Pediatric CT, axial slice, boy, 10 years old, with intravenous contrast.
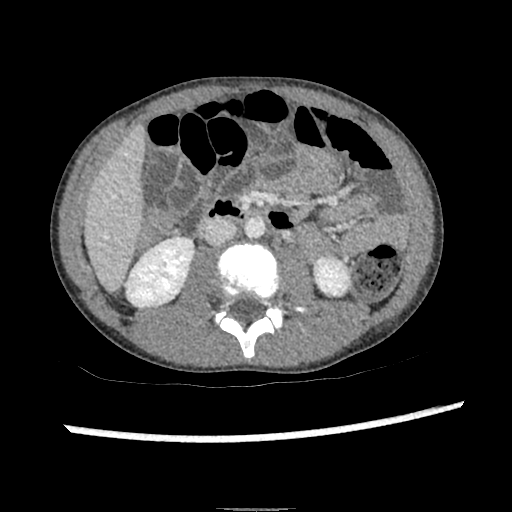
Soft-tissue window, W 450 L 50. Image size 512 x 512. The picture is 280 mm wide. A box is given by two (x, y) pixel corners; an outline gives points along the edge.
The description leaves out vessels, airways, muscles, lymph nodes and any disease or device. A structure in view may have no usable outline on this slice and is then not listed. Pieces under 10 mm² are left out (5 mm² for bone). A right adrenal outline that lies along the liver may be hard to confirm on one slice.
On this slice:
Spinal canal: outline (246, 297) (254, 298) (261, 302) (265, 306) (265, 312) (260, 318) (248, 322) (241, 322) (231, 317) (230, 309) (236, 301)
Liver: outline (139, 124) (144, 129) (139, 226) (126, 275) (116, 290) (109, 291) (98, 279) (90, 261) (84, 234) (86, 200) (100, 171)
Duodenum: outline (218, 197) (230, 199) (242, 210) (250, 208) (285, 210) (293, 218) (295, 226) (287, 230) (276, 231) (271, 229) (266, 221) (257, 214) (251, 215) (241, 227) (228, 218) (218, 218) (210, 221) (204, 217) (204, 212) (211, 202)
Small intestine: outline (254, 89) (267, 89) (308, 106) (345, 116) (375, 140) (391, 162) (407, 201) (409, 231) (404, 250) (378, 242) (357, 255) (322, 256) (311, 264) (300, 255) (291, 236) (297, 222) (290, 207) (325, 204) (334, 208) (362, 184) (356, 179) (358, 172) (350, 166) (337, 178) (341, 186) (328, 194) (278, 194) (256, 189) (240, 196) (218, 195) (204, 208) (196, 237) (178, 229) (180, 212) (177, 209) (156, 204) (144, 209) (142, 171) (147, 121) (154, 116) with a hole (259, 150) (267, 154) (253, 161) (250, 156) with a hole (358, 214) (373, 214) (377, 219) (352, 227) (337, 243) (317, 231) (323, 225) (341, 222)
Large intestine: (114, 288)-(121, 296); outline (154, 206) (166, 211) (175, 210) (178, 213) (178, 217) (173, 226) (173, 229) (169, 234) (153, 244) (135, 258) (134, 254) (142, 220) (146, 211); outline (379, 244) (392, 246) (401, 252) (403, 257) (403, 272) (398, 284) (389, 295) (380, 301) (368, 303) (357, 299) (353, 295) (353, 274) (358, 257)
Right kidney: outline (172, 237) (189, 238) (194, 245) (183, 285) (175, 296) (161, 305) (150, 307) (134, 305) (125, 294) (125, 285) (130, 271) (145, 252) (159, 242)
Left kidney: outline (322, 258) (331, 258) (337, 260) (341, 262) (346, 268) (349, 274) (350, 281) (349, 287) (344, 294) (335, 297) (329, 296) (324, 293) (318, 285) (314, 275) (314, 265) (318, 260)
Skeleton: outline (269, 308) (277, 308) (281, 311) (281, 325) (278, 328) (275, 327) (273, 329) (273, 333) (264, 332) (256, 338) (254, 344) (254, 354) (249, 358) (244, 355) (237, 338) (233, 334) (223, 330) (215, 320) (216, 314) (224, 311) (224, 316) (235, 320) (245, 333) (254, 322) (266, 315) (266, 311); outline (238, 244) (258, 244) (270, 252) (275, 259) (277, 287) (269, 296) (261, 297) (253, 290) (243, 287) (237, 293) (231, 294) (224, 288) (229, 280) (220, 273) (218, 267) (220, 256) (228, 248)
Outer skin contour: outline (224, 76) (308, 80) (367, 104) (390, 120) (411, 142) (427, 166) (437, 190) (443, 241) (439, 265) (424, 299) (388, 337) (325, 369) (286, 375) (247, 371) (194, 373) (151, 363) (106, 338) (74, 304) (56, 270) (50, 242) (52, 207) (62, 174) (83, 139) (104, 119) (150, 94) (189, 80)